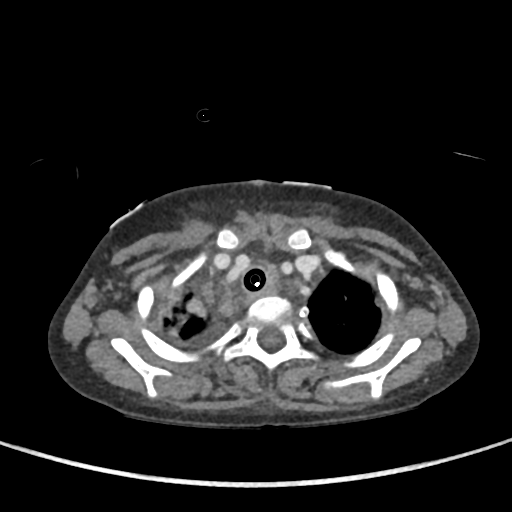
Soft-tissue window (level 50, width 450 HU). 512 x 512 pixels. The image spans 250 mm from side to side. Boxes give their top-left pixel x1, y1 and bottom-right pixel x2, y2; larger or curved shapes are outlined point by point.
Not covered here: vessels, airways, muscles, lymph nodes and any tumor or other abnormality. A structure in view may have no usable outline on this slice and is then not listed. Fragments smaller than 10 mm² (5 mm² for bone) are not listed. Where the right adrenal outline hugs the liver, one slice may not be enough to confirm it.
Axial CT image, 2 y, boy, with contrast.
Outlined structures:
Spinal canal: x1=259 y1=327 x2=282 y2=350
Right lung: x1=180 y1=317 x2=206 y2=338
Left lung: outline [333, 270, 348, 273, 367, 283, 380, 313, 379, 326, 372, 339, 363, 348, 352, 353, 340, 353, 325, 346, 308, 317, 310, 297]; 10.8 cm²
Esophagus: outline [270, 280, 274, 283, 276, 287, 276, 293, 259, 297, 244, 308, 244, 296, 249, 294, 255, 294, 262, 291]
Bones: outline [114, 338, 121, 338, 125, 340, 143, 361, 151, 366, 165, 370, 170, 374, 156, 374, 153, 376, 152, 385, 156, 393, 154, 396, 151, 396, 148, 393, 143, 376, 113, 347, 111, 341]; x1=137 y1=287 x2=153 y2=318; outline [143, 329, 148, 330, 162, 341, 180, 352, 189, 356, 194, 356, 195, 359, 189, 361, 172, 361, 161, 357, 147, 343, 142, 333]; outline [202, 255, 205, 258, 201, 265, 182, 282, 174, 286, 174, 279, 191, 263]; outline [234, 324, 237, 324, 239, 327, 239, 332, 227, 341, 222, 346, 219, 352, 216, 347, 211, 347]; x1=217 y1=230 x2=237 y2=248; outline [285, 325, 292, 327, 299, 343, 299, 348, 308, 352, 313, 357, 291, 357, 281, 361, 271, 368, 251, 355, 236, 355, 225, 359, 224, 354, 226, 350, 241, 342, 246, 336, 248, 328, 250, 327, 255, 327, 257, 329, 257, 344, 266, 353, 274, 354, 282, 349, 287, 343, 285, 334, 281, 328]; x1=249 y1=297 x2=289 y2=321; x1=288 y1=230 x2=311 y2=249; x1=299 y1=323 x2=310 y2=337; x1=326 y1=251 x2=353 y2=270; outline [412, 338, 418, 338, 420, 341, 419, 345, 415, 350, 404, 357, 385, 374, 381, 384, 381, 393, 379, 396, 372, 396, 371, 384, 368, 381, 353, 382, 342, 386, 333, 386, 328, 384, 353, 376, 369, 373, 382, 368, 395, 356, 403, 344, 407, 340]; outline [388, 334, 392, 335, 391, 341, 377, 359, 371, 363, 362, 366, 348, 365, 357, 356]; x1=377 y1=274 x2=397 y2=310
Skin surface: outline [238, 180, 277, 180, 287, 186, 314, 186, 356, 194, 378, 202, 404, 218, 451, 271, 475, 315, 479, 340, 473, 360, 464, 373, 424, 403, 401, 413, 350, 423, 287, 429, 212, 429, 143, 421, 123, 415, 71, 387, 54, 366, 48, 348, 48, 331, 60, 303, 106, 232, 163, 194, 190, 186]